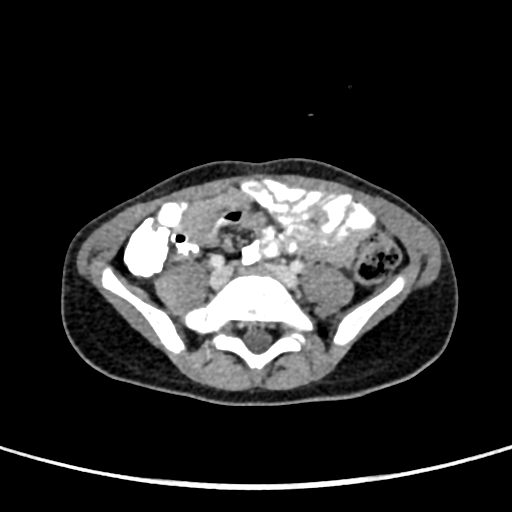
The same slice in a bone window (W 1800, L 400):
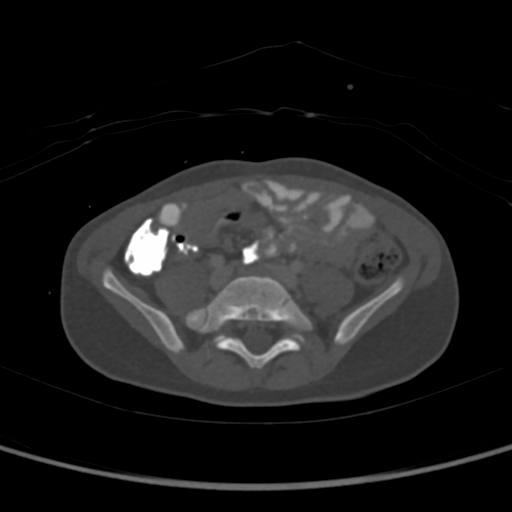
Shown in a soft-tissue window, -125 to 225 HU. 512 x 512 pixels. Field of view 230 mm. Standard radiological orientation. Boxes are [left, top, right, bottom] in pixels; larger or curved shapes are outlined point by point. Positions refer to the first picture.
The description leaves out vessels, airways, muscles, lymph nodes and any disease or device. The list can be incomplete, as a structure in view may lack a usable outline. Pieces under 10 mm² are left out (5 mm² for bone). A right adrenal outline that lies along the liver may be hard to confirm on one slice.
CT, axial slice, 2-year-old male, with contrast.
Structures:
Small intestine: outline 251,178 268,178 297,188 345,192 369,209 377,218 377,227 359,238 352,268 309,261 297,254 235,266 229,260 240,259 240,250 255,236 251,229 238,225 218,229 219,246 206,248 199,257 167,268 171,230 156,218 157,209 169,201 210,197; 26.8 cm². The large intestine is at [124, 216, 169, 277]; [353, 230, 402, 285]; 8.1 cm². Bones at outline 108,268 131,294 144,303 162,311 169,318 183,344 183,348 181,350 176,353 168,349 161,341 149,321 132,303 104,287 102,284 102,277 104,271; outline 250,275 268,276 279,282 309,320 311,328 300,329 284,321 239,319 230,319 216,330 205,332 187,325 186,316 190,312 205,308 232,280; outline 220,334 227,337 239,339 251,353 256,355 264,353 280,339 289,337 293,334 299,334 304,340 302,342 299,342 300,348 298,350 282,351 266,362 260,368 257,368 251,367 239,354 234,351 228,349 219,349 216,347 214,339; outline 399,277 403,280 403,285 401,289 395,295 387,299 380,305 351,339 344,344 336,343 334,341 334,338 343,319 354,310 379,295. The skin surface is at outline 284,158 325,162 355,174 403,199 435,228 448,250 458,295 453,330 440,355 414,376 368,395 339,401 263,407 220,405 155,391 114,379 88,364 71,344 61,312 64,261 78,232 107,210 186,169 216,161 259,162.